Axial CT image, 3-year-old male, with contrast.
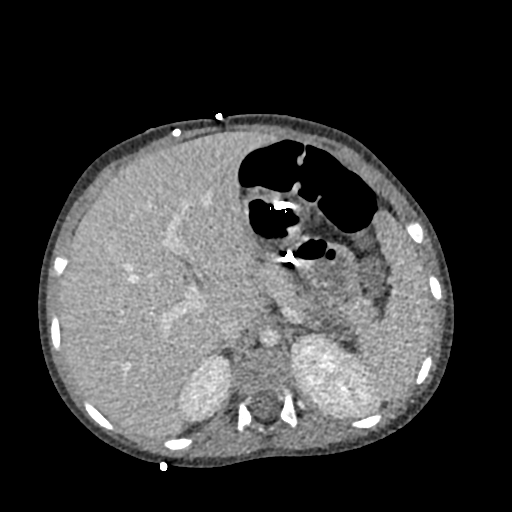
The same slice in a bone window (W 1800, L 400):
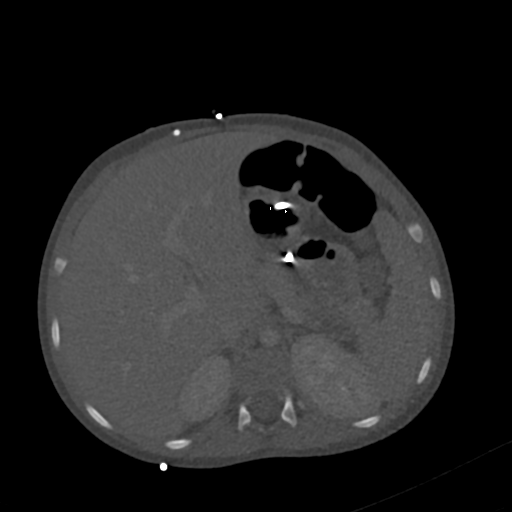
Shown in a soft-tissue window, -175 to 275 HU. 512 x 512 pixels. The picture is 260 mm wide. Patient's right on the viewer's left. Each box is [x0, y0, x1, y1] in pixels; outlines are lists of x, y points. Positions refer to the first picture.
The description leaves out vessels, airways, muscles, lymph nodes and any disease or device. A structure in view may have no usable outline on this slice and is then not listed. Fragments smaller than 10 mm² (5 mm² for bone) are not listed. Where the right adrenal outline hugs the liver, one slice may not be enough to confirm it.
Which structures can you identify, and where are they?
Liver: outline 229,131 267,132 276,136 247,150 240,157 235,171 241,223 257,250 253,275 261,300 240,331 200,361 180,384 175,395 175,409 186,422 185,427 168,437 141,436 120,427 98,411 79,389 66,361 60,334 59,298 73,237 100,192 125,168 167,146; 111.0 cm²
Right kidney: outline 212,354 220,354 229,362 230,390 228,397 220,409 212,416 202,421 189,421 178,412 176,406 178,391 187,376; 7.0 cm²
Large intestine: outline 284,137 304,139 331,152 352,167 376,192 381,206 374,214 372,224 379,253 389,269 386,293 380,302 371,301 363,293 356,244 352,237 342,235 301,199 274,192 238,190 236,173 243,155 257,146; 25.4 cm²
Stomach: outline 250,193 277,194 299,200 313,210 316,216 316,224 279,245 269,248 262,247 248,232 242,218 242,200; 8.0 cm²
Spinal canal: [249, 390, 282, 420]
Pancreas: outline 259,261 280,266 293,278 305,295 312,313 312,317 310,319 306,319 278,298 265,295 260,291 254,272; [342, 297, 382, 334]; 6.7 cm²
Small intestine: outline 305,234 321,236 355,253 361,295 349,299 340,308 354,334 349,346 308,326 314,313 306,294 292,274 270,258 273,249; 14.4 cm²
Left kidney: outline 308,333 323,336 362,361 379,396 380,405 376,413 354,419 335,419 318,413 305,402 292,377 290,353 297,339; 14.4 cm²
Spleen: outline 382,209 397,220 417,247 434,306 431,339 421,368 410,387 399,398 386,404 382,402 357,349 359,337 384,316 388,303 390,267 381,253 374,227 374,218; 22.0 cm²
Bones: [51, 317, 60, 348]; [54, 257, 67, 274]; outline 87,403 91,405 108,421 112,427 110,429 99,424 88,413 85,405; [165, 438, 191, 449]; [238, 404, 250, 430]; [281, 394, 296, 426]; [353, 415, 380, 427]; [407, 223, 422, 242]; [416, 357, 431, 383]; [429, 277, 441, 298]
Skin surface: outline 263,113 309,120 351,136 391,171 420,206 441,246 453,297 453,334 445,370 429,400 412,419 391,434 355,449 324,455 265,457 215,467 163,466 139,459 92,433 69,409 52,381 42,350 38,322 40,273 48,240 80,176 115,145 151,128 173,122